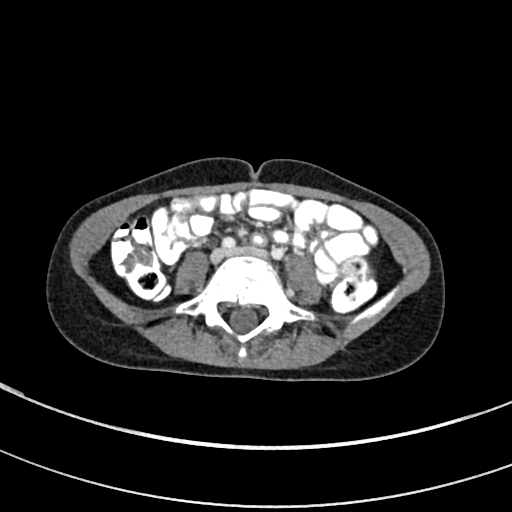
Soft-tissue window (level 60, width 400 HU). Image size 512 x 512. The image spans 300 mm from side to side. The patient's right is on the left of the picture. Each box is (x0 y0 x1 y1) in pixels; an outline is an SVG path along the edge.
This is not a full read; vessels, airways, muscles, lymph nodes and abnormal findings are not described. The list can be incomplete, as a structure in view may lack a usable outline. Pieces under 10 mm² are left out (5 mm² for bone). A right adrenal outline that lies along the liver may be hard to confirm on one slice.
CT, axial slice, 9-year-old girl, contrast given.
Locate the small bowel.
Outline M246 189H266L300 200L342 204L359 214L367 224L375 226L377 246L368 255L354 254L344 258L333 283L324 287L316 278L311 253L274 242L259 247L248 240L253 230L268 233L282 228L292 232L294 212L289 210L276 222L250 216L219 221L201 246L184 249L174 264L166 265L160 259L151 221L156 208L168 204L175 196L235 193Z.
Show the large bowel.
Outline M139 214L149 216L155 254L171 286L169 295L157 303L145 301L137 296L118 276L111 259L110 239L113 232L122 222Z; (330 256 377 314).
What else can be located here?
- Bone: outline M237 256H251L266 262L275 273L287 300L297 308L311 313L313 318H300L289 322L285 320L279 328L271 331L264 328L242 342L238 336L249 333L269 315L265 305L241 304L237 300L219 301L216 304L217 312L231 332L217 324L208 325L202 312L194 315L176 311L181 304L197 297L228 259Z; outline M393 291L394 292L391 298L376 313L362 317L354 321L356 317Z
- Body surface (skin): outline M213 157L236 158L253 164L276 159L308 162L384 196L418 218L437 245L445 285L441 325L426 352L406 368L373 379L278 381L119 367L94 359L72 345L56 327L46 298L50 256L66 222L83 205L104 194L180 164Z